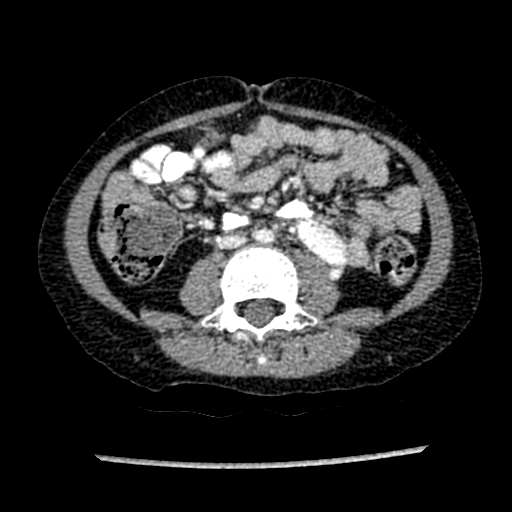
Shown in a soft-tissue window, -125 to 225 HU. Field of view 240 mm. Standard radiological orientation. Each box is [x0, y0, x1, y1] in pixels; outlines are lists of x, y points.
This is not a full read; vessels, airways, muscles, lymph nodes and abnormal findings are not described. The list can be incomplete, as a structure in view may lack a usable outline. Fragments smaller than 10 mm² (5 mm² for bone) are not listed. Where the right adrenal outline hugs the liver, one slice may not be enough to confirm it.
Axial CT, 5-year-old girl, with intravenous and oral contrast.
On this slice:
Small bowel: outline 267,118 303,126 349,130 375,141 385,151 393,173 416,187 420,199 419,229 412,233 395,231 384,236 374,245 368,260 362,265 350,263 334,267 310,255 292,226 275,215 247,215 227,220 202,203 181,201 138,200 111,207 103,205 113,172 146,148 218,144
Large bowel: outline 140,201 171,204 181,214 183,224 158,271 147,281 138,283 123,279 114,271 98,237 98,228 107,213 117,204; [372, 234, 417, 283]
Bone: outline 258,248 275,250 293,265 297,279 297,293 293,302 310,316 297,311 293,318 300,325 307,323 290,330 272,328 258,338 258,330 282,315 287,308 285,302 268,296 251,297 236,301 232,305 235,314 253,326 254,331 241,328 230,331 225,326 220,329 219,325 214,324 220,322 221,311 202,324 207,316 225,302 221,280 228,262 239,252
Body surface (skin): outline 206,76 229,76 249,82 287,77 334,82 383,105 428,143 455,179 469,206 481,256 482,286 476,309 462,332 445,349 421,365 379,385 266,397 199,384 146,389 115,375 79,345 48,296 38,269 38,238 50,201 77,160 115,119 165,88